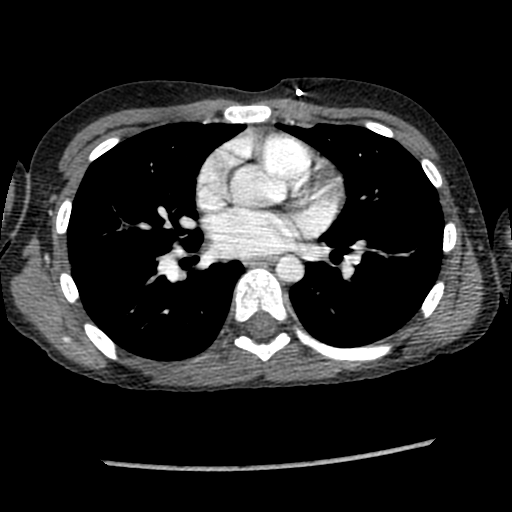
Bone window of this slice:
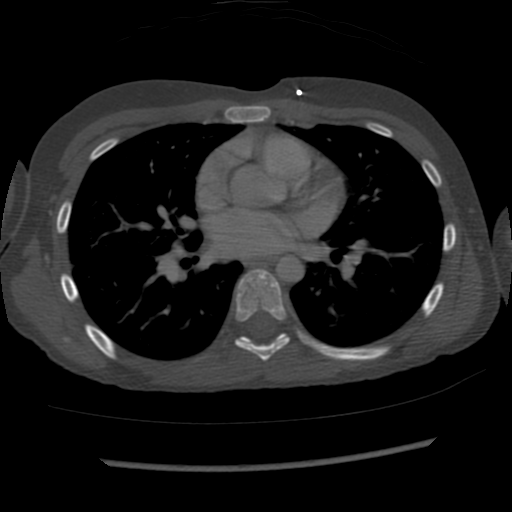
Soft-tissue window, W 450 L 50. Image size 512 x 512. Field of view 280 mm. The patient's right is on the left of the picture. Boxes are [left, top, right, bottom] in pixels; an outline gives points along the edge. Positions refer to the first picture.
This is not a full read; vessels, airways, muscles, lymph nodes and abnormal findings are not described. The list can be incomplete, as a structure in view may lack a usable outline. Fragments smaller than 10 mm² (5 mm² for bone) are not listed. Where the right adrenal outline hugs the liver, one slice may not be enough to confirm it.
Axial CT image, male, 10 years old, with intravenous contrast.
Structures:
Right lung: outline 186,122 240,124 243,128 215,147 199,167 193,196 196,217 184,214 177,219 177,224 184,230 198,229 203,237 201,243 194,251 187,250 181,241 187,234 179,235 168,251 155,257 155,273 145,283 150,284 159,276 171,284 184,281 189,270 180,263 192,257 197,257 190,268 196,272 212,264 235,260 243,270 233,286 223,323 204,349 181,359 152,359 119,345 88,314 72,276 68,226 80,184 96,159 146,130 with a hole 159,204 170,213 174,225 172,230 161,227 162,221 156,211 with a hole 143,221 152,228 141,230 134,226
Heart: outline 256,129 289,134 325,158 343,183 343,204 327,228 300,247 277,255 223,260 213,253 200,225 196,206 198,175 215,149 242,132
Spinal canal: [246, 312, 276, 340]
Esophagus: [246, 257, 272, 267]
Left lung: outline 317,124 358,126 394,140 418,162 437,193 443,216 439,270 420,306 400,327 362,345 340,347 318,339 303,325 290,299 291,288 304,276 309,262 332,266 344,281 351,283 366,252 388,255 370,247 362,238 348,246 338,263 332,262 330,254 334,248 321,236 338,218 346,203 345,175 318,149 284,129 287,126 307,129
Skeleton: [56, 201, 70, 232]; [60, 274, 77, 301]; outline 87,324 100,330 112,342 115,356 113,358 107,356 102,352 88,337 85,329 85,326; [90, 138, 117, 159]; [224, 105, 270, 121]; outline 282,333 284,333 289,338 289,341 284,346 275,351 266,360 263,360 251,351 239,347 235,343 236,339 241,336 245,336 256,345 268,345; [236, 269, 285, 321]; [298, 331, 318, 347]; [321, 347, 387, 360]; [366, 122, 392, 136]; [422, 160, 441, 186]; outline 438,283 442,283 443,292 436,306 432,312 427,316 422,306 430,291; [443, 224, 456, 251]
Outer skin contour: outline 296,77 368,82 395,90 415,101 436,120 457,148 484,214 493,221 510,222 510,292 477,340 420,365 370,379 194,392 130,389 85,377 58,364 16,329 1,298 1,211 15,174 61,117 90,96 130,82 177,80 261,90